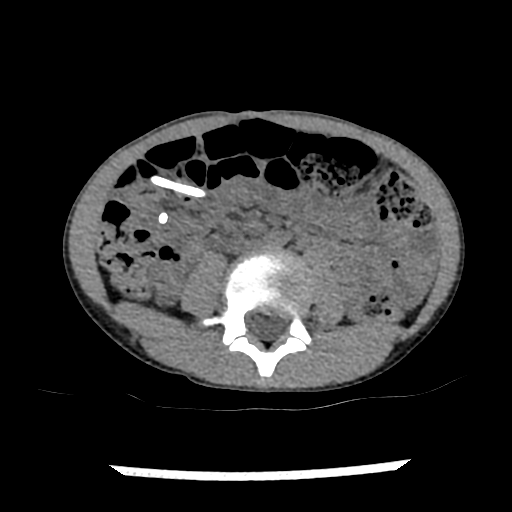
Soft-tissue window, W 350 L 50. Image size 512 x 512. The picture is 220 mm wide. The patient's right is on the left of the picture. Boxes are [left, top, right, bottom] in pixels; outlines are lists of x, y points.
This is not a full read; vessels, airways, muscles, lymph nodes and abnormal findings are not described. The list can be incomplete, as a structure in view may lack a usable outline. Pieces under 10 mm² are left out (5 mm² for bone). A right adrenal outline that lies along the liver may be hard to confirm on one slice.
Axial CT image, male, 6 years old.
Anatomy:
[{"structure": "large bowel", "location": ["outline 134,161 138,176 125,190 123,197 135,209 140,223 151,231 157,254 152,293 144,300 130,299 114,289 110,284 110,274 99,263 94,252 96,229 106,194 115,178", "outline 190,135 195,135 196,137 195,152 193,156 183,164 181,179 172,177 144,158 144,152 148,148 163,142", "outline 251,117 295,130 351,137 365,142 422,192 437,215 436,224 425,231 410,231 381,221 358,203 334,202 304,185 296,168 285,157 264,160 251,156 238,124 240,120", "[348, 290, 405, 322]"]},
{"structure": "small bowel", "location": ["outline 230,123 237,125 245,152 250,157 260,161 285,159 295,170 298,181 328,202 353,204 364,209 377,222 405,232 420,234 436,230 440,241 439,266 434,283 421,302 409,309 386,291 369,288 361,291 346,309 340,285 325,254 313,248 288,249 286,245 292,234 281,227 273,227 262,233 226,236 210,243 191,266 174,305 159,306 155,300 159,257 154,233 141,221 136,207 125,197 140,177 136,159 141,158 174,180 182,180 185,164 196,154 200,133"]},
{"structure": "bone", "location": ["outline 260,256 265,256 274,264 276,261 279,266 279,268 274,267 273,271 267,273 264,278 266,288 273,291 274,295 266,301 258,302 245,312 243,315 245,333 242,336 261,352 273,352 293,336 290,333 290,326 297,318 310,338 305,349 282,356 269,376 261,375 256,363 246,353 232,351 229,345 223,342 225,326 222,322 204,323 208,319 220,319 227,311 226,290 231,275 237,267 246,260"]},
{"structure": "body surface (skin)", "location": ["outline 248,111 309,112 391,138 412,150 435,171 455,203 463,230 463,267 453,298 437,324 408,354 366,381 343,389 315,393 250,393 201,385 153,367 123,349 92,320 70,284 62,251 68,216 88,179 115,152 186,116 201,112 237,114"]}]